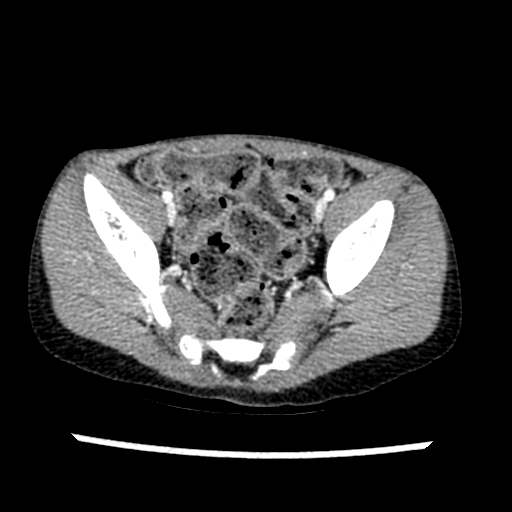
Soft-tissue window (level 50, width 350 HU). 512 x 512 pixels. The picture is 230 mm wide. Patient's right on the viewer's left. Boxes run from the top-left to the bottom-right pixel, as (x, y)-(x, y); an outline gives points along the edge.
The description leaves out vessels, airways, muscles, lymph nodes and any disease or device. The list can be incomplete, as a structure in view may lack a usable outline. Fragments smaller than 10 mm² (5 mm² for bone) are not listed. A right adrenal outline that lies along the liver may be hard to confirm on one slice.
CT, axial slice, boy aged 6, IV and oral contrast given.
On this slice:
[{"structure": "small bowel", "location": ["outline (166, 148) (190, 151) (247, 149) (258, 159) (253, 180) (246, 191) (233, 202) (221, 221) (199, 233) (186, 250) (175, 243) (177, 206) (174, 192) (147, 185) (134, 172) (142, 157)"], "area": "area 14.3 cm²"},
{"structure": "large bowel", "location": ["outline (322, 154) (340, 159) (345, 166) (345, 175) (341, 184) (328, 186) (317, 198) (313, 227) (306, 240) (307, 252) (292, 276) (280, 281) (261, 272) (257, 277) (242, 282) (220, 304) (205, 298) (192, 280) (188, 260) (190, 250) (199, 238) (220, 225) (250, 190) (263, 157)"], "area": "area 25.3 cm²"},
{"structure": "rectum", "location": ["(218, 281)-(269, 332)"], "area": "area 4.0 cm²"},
{"structure": "bone", "location": ["outline (88, 174) (100, 182) (120, 209) (152, 241) (159, 264) (157, 296) (170, 320) (167, 327) (158, 322) (148, 296) (125, 274) (98, 235) (90, 219) (84, 194) (84, 179)", "(179, 335)-(201, 364)", "(207, 339)-(263, 361)", "(211, 365)-(218, 374)", "outline (289, 342) (292, 342) (294, 344) (294, 352) (287, 361) (289, 367) (287, 369) (269, 368) (263, 374) (258, 375) (254, 378) (260, 366) (271, 364) (276, 356) (277, 351) (281, 346)", "outline (381, 200) (390, 201) (393, 207) (391, 225) (381, 253) (358, 284) (343, 294) (336, 295) (327, 281) (326, 264) (329, 250) (336, 237) (344, 229)"]},
{"structure": "body surface (skin)", "location": ["outline (206, 133) (271, 134) (312, 140) (392, 162) (423, 180) (445, 214) (459, 269) (461, 323) (448, 350) (431, 363) (367, 393) (316, 405) (280, 408) (243, 407) (121, 383) (78, 369) (48, 352) (36, 337) (30, 322) (27, 274) (38, 214) (59, 171) (71, 158) (93, 148) (128, 146)"]}]